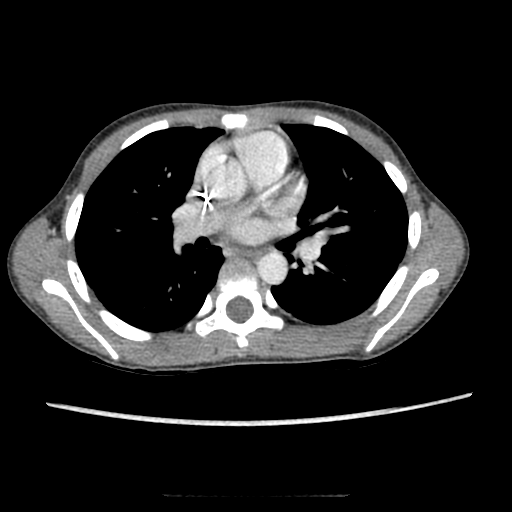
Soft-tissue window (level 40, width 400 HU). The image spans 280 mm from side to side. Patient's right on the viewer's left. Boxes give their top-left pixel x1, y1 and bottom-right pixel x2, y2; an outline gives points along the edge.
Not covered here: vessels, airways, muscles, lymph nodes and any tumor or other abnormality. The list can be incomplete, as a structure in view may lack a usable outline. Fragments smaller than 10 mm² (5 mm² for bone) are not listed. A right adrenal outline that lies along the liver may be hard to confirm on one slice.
CT, axial slice, 8 y, male, with intravenous and oral contrast.
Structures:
[{"structure": "right lung", "location": ["outline [170, 128, 216, 128, 221, 131, 199, 154, 191, 184, 169, 217, 171, 248, 177, 256, 183, 254, 182, 249, 187, 244, 194, 246, 199, 238, 205, 238, 211, 246, 221, 249, 223, 260, 215, 282, 195, 314, 176, 327, 150, 331, 125, 321, 98, 298, 78, 262, 76, 231, 86, 195, 108, 165, 141, 138] with a hole [166, 164, 172, 172, 169, 179, 163, 171]"]},
{"structure": "heart", "location": ["outline [261, 128, 279, 129, 291, 141, 305, 171, 307, 196, 295, 219, 278, 235, 253, 242, 230, 241, 215, 234, 199, 212, 194, 196, 195, 170, 204, 149, 220, 136]"]},
{"structure": "spinal canal", "location": ["x1=226 y1=296 x2=253 y2=322"]},
{"structure": "esophagus", "location": ["x1=234 y1=246 x2=259 y2=260"]},
{"structure": "left lung", "location": ["outline [285, 124, 328, 128, 348, 137, 382, 166, 399, 191, 407, 212, 407, 242, 393, 274, 362, 311, 335, 323, 305, 321, 281, 306, 272, 293, 272, 288, 282, 284, 293, 270, 300, 269, 305, 276, 313, 276, 317, 269, 332, 274, 320, 260, 322, 248, 333, 236, 352, 229, 349, 223, 326, 224, 337, 214, 348, 212, 336, 204, 306, 220, 308, 226, 322, 226, 298, 239, 290, 251, 278, 248, 279, 243, 302, 229, 298, 215, 310, 185, 304, 162, 284, 129]"]},
{"structure": "bones", "location": ["outline [45, 279, 53, 279, 59, 282, 65, 288, 76, 305, 81, 316, 111, 346, 117, 354, 116, 358, 112, 357, 101, 343, 82, 325, 73, 308, 65, 299, 56, 294, 49, 293, 44, 289, 42, 282]", "outline [79, 195, 82, 197, 81, 211, 73, 235, 69, 239, 65, 233, 65, 222, 71, 205]", "outline [69, 261, 73, 262, 78, 267, 84, 279, 88, 297, 87, 301, 79, 295, 71, 281, 67, 267, 67, 263]", "outline [103, 311, 108, 312, 128, 325, 144, 332, 148, 336, 148, 338, 145, 340, 131, 340, 121, 336, 105, 323, 101, 315]", "outline [163, 120, 167, 121, 167, 127, 150, 131, 132, 143, 124, 147, 122, 146, 124, 141, 138, 130, 145, 126]", "outline [245, 279, 255, 282, 256, 291, 261, 297, 261, 306, 270, 316, 279, 318, 282, 321, 281, 327, 258, 327, 244, 335, 247, 340, 247, 345, 241, 347, 236, 340, 240, 335, 235, 332, 229, 332, 220, 328, 212, 330, 205, 335, 200, 335, 196, 331, 196, 324, 210, 316, 216, 310, 216, 300, 222, 292, 220, 284, 224, 285, 230, 281, 239, 282] with a hole [236, 295, 242, 295, 248, 298, 254, 309, 251, 317, 242, 324, 232, 321, 226, 315, 225, 311, 227, 302]", "x1=200 y1=295 x2=211 y2=314", "x1=222 y1=114 x2=246 y2=128", "x1=266 y1=291 x2=276 y2=307", "x1=314 y1=116 x2=346 y2=133", "outline [431, 268, 434, 268, 438, 272, 438, 276, 436, 279, 430, 284, 420, 288, 413, 295, 401, 315, 382, 334, 373, 347, 369, 350, 366, 349, 376, 332, 389, 322, 401, 309, 406, 300, 407, 295, 421, 274, 424, 271]", "outline [402, 267, 406, 268, 407, 270, 405, 278, 400, 288, 390, 302, 375, 315, 374, 312, 378, 306, 382, 292, 397, 271]", "x1=384 y1=162 x2=406 y2=191", "x1=408 y1=213 x2=421 y2=246"]},
{"structure": "skin surface", "location": ["outline [289, 100, 335, 104, 372, 120, 394, 140, 418, 176, 463, 228, 468, 243, 465, 269, 435, 314, 407, 340, 387, 353, 358, 361, 270, 363, 193, 372, 128, 371, 106, 365, 67, 343, 20, 299, 8, 274, 10, 246, 20, 229, 58, 191, 87, 144, 107, 125, 130, 112, 165, 103, 242, 105]"]}]